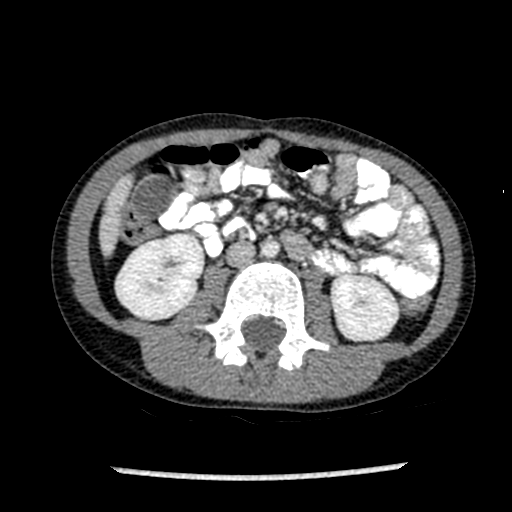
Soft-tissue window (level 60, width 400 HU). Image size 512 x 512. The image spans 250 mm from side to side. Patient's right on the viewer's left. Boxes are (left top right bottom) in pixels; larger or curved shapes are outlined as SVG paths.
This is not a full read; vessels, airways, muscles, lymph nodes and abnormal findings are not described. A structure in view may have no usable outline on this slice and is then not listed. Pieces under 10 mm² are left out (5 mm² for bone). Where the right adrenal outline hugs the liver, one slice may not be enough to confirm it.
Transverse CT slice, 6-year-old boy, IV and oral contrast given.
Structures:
[{"structure": "liver", "location": ["outline M127 174L131 175V186L124 201L120 226L113 242L111 252L106 255L104 254L102 249L100 239V228L104 208L108 196L114 185L120 178Z"]},
{"structure": "gallbladder", "location": ["outline M155 174L164 175L170 180L175 191V195L171 204L163 213L156 216H148L135 210L130 201L138 183L144 178Z"]},
{"structure": "small bowel", "location": ["outline M355 158L377 164L402 181L419 199L431 219L439 245V272L435 283L417 296L400 293L368 271L328 273L291 255L276 235L262 239L234 238L220 254L212 256L194 231L169 229L159 220L170 209L178 192L209 184L231 164L301 175Z"]},
{"structure": "large bowel", "location": ["outline M128 208L144 217L151 219L159 227L160 231L155 236L138 243L130 244L125 242L121 238V227L124 211Z", "outline M217 141L235 142L241 150V156L230 163L215 168L188 169L167 165L161 162L157 155L159 148L166 144H207Z", "outline M292 144H306L323 148L329 153L331 160L325 164L305 171H290L281 162L280 155L286 147Z", "outline M425 294L429 295V299L425 309L421 313L417 315H407L401 311L399 306V301L401 299L413 300Z"]},
{"structure": "right kidney", "location": ["outline M182 232L191 234L202 249L201 265L189 278L193 282L189 300L178 312L166 317L143 318L136 315L116 293V279L121 269L139 246Z"]},
{"structure": "left kidney", "location": ["outline M354 275L368 276L377 280L387 288L396 302L398 314L395 323L391 330L379 339L351 340L336 323L331 302V284L338 277Z"]},
{"structure": "bone", "location": ["outline M258 263H277L295 275L303 298L305 331L314 340L328 345L326 350L308 348L302 355L301 364L298 367L293 364L290 370L279 364L283 355L279 345L286 328L283 320L273 314L265 316L259 312L242 321L240 331L244 342L238 348L246 360L241 365L224 364L216 356V340L205 328L221 317L228 292L237 276L243 269Z"]},
{"structure": "body surface (skin)", "location": ["outline M200 113L328 120L397 148L437 179L456 204L469 232L475 263V287L463 328L433 368L385 399L346 410L284 413L206 409L173 403L142 391L103 368L83 350L62 317L52 284V240L60 210L82 174L111 147L154 124Z"]}]